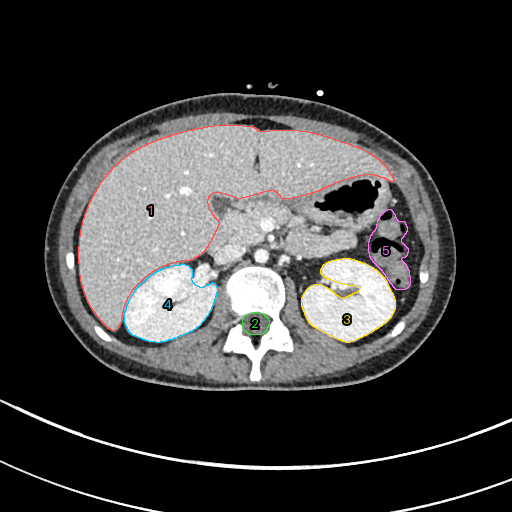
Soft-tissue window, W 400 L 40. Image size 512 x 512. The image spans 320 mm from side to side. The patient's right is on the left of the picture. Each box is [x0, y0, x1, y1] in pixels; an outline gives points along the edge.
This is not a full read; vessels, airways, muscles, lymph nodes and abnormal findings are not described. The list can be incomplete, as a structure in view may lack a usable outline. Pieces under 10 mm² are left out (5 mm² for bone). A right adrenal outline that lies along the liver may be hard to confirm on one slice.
Pediatric CT, axial slice, girl aged 16, contrast given.
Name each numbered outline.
1: liver
2: spinal canal
3: left kidney
4: right kidney
5: large intestine
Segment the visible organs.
| Label | Position |
|---|---|
| Spinal canal | [242, 312, 269, 334] |
| Liver | outline 224,124 252,126 259,131 299,130 321,134 369,152 387,167 394,180 373,174 358,175 292,198 281,198 273,190 241,198 212,193 207,202 219,224 206,249 193,259 164,265 146,276 127,298 119,326 111,330 90,307 79,275 80,229 94,192 112,167 137,148 179,132; about 105.7 cm² on this slice |
| Gallbladder | [209, 194, 232, 219]; about 1.7 cm² on this slice |
| Stomach | outline 368,176 385,181 390,190 390,197 383,211 361,230 351,230 313,221 284,203 285,200 303,198 340,183; about 14.2 cm² on this slice |
| Pancreas | outline 266,206 286,207 291,211 291,215 289,219 282,225 279,225 271,216 263,216 259,221 261,229 265,232 265,237 261,242 247,245 239,244 236,242 232,235 232,227 236,216 240,213 250,212 255,208; about 5.4 cm² on this slice |
| Duodenum | outline 270,192 277,196 278,203 259,205 252,209 240,211 237,213 233,219 230,229 230,235 233,242 226,243 214,254 210,255 208,253 208,249 222,222 232,207 242,199; about 4.3 cm² on this slice |
| Small intestine | [281, 214, 357, 257]; about 8.1 cm² on this slice |
| Large intestine | [368, 209, 410, 289]; about 9.0 cm² on this slice |
| Right kidney | outline 180,264 188,265 192,269 191,279 196,285 202,287 215,283 217,292 208,315 192,331 166,341 148,341 132,335 124,323 124,311 134,290 154,272; about 20.0 cm² on this slice |
| Left kidney | outline 342,258 354,259 376,269 387,281 395,299 395,309 385,323 349,342 312,326 301,306 303,293 313,284 321,284 342,298 359,289 354,285 328,279 320,273 323,264; about 21.0 cm² on this slice |
| Skeleton | [66, 254, 73, 267]; [95, 327, 109, 340]; outline 254,266 273,271 281,280 284,300 278,317 287,329 292,344 290,351 269,349 264,353 259,362 260,377 257,380 250,377 252,361 245,354 225,349 230,331 238,325 256,349 273,321 269,315 260,311 241,315 232,308 232,300 227,292 228,282 236,271; [392, 323, 403, 335]; [420, 273, 427, 281] |
| Outer skin contour | outline 220,92 291,97 344,110 396,140 421,163 435,183 453,230 455,277 439,321 425,340 396,367 367,381 323,389 205,391 172,387 135,379 111,369 76,338 58,312 46,279 44,240 52,207 74,165 95,142 119,124 170,102 |